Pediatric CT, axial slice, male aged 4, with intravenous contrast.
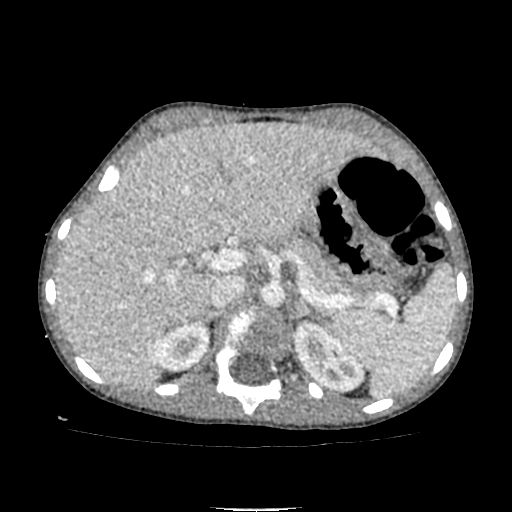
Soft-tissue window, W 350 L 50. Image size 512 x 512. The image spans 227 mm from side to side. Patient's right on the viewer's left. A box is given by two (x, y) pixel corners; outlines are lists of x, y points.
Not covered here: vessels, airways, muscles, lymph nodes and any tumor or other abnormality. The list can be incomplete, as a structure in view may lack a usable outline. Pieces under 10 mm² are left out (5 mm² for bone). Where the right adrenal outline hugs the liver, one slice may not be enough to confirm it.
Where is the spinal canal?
Outline (241, 354) (255, 354) (264, 358) (269, 366) (268, 377) (257, 384) (244, 384) (237, 381) (230, 373) (229, 368) (233, 359).
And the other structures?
Liver: outline (250, 122) (285, 123) (347, 132) (369, 142) (384, 154) (354, 154) (331, 178) (317, 183) (305, 201) (294, 230) (280, 241) (263, 244) (234, 234) (206, 249) (178, 254) (173, 259) (176, 267) (217, 275) (205, 313) (166, 330) (153, 341) (149, 358) (159, 373) (153, 382) (132, 385) (104, 376) (73, 347) (58, 310) (58, 264) (76, 220) (87, 207) (117, 184) (133, 157) (155, 140) (193, 128)
Right kidney: outline (195, 321) (203, 322) (207, 326) (209, 332) (207, 346) (200, 358) (189, 367) (180, 370) (168, 370) (160, 367) (151, 356) (151, 349) (154, 343) (164, 334)
Right adrenal gland: (206, 311)-(218, 337)
Pancreas: outline (294, 236) (300, 236) (311, 243) (332, 269) (351, 287) (351, 291) (346, 294) (330, 295) (316, 290) (303, 272) (300, 258) (289, 247) (289, 241)
Left kidney: outline (303, 320) (313, 322) (329, 332) (359, 363) (364, 374) (358, 386) (347, 391) (331, 389) (316, 380) (304, 368) (295, 346) (296, 326)
Left adrenal gland: (296, 303)-(324, 322)
Stomach: outline (322, 182) (329, 182) (337, 189) (367, 237) (397, 269) (401, 276) (397, 286) (363, 288) (351, 283) (309, 234) (304, 226) (303, 216) (312, 192)
Spleen: outline (442, 263) (447, 263) (453, 273) (454, 305) (448, 332) (437, 355) (428, 369) (409, 386) (389, 395) (374, 395) (369, 388) (369, 371) (330, 329) (329, 321) (342, 312) (369, 310) (402, 322) (407, 303)
Large intestine: outline (357, 155) (374, 155) (397, 162) (418, 180) (427, 197) (427, 211) (434, 218) (437, 234) (447, 248) (445, 259) (429, 267) (421, 265) (409, 269) (369, 231) (335, 182) (342, 167)
Bones: (46, 279)-(56, 303); (58, 219)-(70, 239); (75, 357)-(101, 383); (98, 167)-(119, 191); (155, 384)-(178, 395); outline (227, 345) (235, 351) (228, 360) (228, 372) (232, 379) (238, 384) (249, 387) (264, 386) (268, 385) (273, 380) (278, 380) (280, 385) (278, 390) (280, 396) (277, 399) (265, 399) (261, 401) (251, 413) (247, 413) (242, 403) (236, 397) (226, 395) (222, 391) (219, 392) (217, 390) (220, 376) (218, 371) (218, 363) (216, 360) (217, 355); (229, 312)-(249, 339); (308, 383)-(322, 398); (363, 398)-(392, 413); (433, 342)-(451, 373); (434, 200)-(451, 230); (456, 273)-(465, 300)
Skin surface: outline (185, 101) (254, 107) (355, 104) (384, 117) (416, 146) (458, 219) (467, 245) (473, 284) (471, 319) (463, 349) (448, 377) (432, 394) (407, 411) (374, 425) (348, 430) (298, 431) (251, 425) (196, 424) (155, 417) (108, 402) (91, 393) (71, 375) (48, 339) (38, 304) (38, 275) (48, 232) (66, 204) (136, 121) (158, 107)